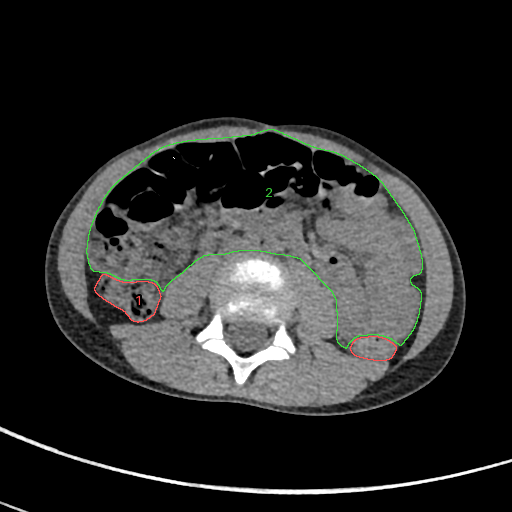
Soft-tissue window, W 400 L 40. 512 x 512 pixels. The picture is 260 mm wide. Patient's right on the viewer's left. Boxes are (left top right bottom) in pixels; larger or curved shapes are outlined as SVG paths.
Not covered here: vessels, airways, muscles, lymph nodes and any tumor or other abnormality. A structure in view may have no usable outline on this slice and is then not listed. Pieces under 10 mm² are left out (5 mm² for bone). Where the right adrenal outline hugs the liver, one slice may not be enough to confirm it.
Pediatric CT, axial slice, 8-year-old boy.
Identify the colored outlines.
1: large intestine
2: small intestine
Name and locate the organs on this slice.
[{"structure": "small intestine", "location": ["outline M267 129L336 152L359 164L383 183L404 213L415 233L422 269L410 279L421 292L419 314L413 330L401 345L388 337L368 334L355 337L346 348L341 346L336 339V300L332 292L299 258L289 255L259 250L204 255L163 291L150 279L124 280L90 268L87 240L98 207L110 188L151 153L176 142L250 135Z"]},
{"structure": "large intestine", "location": ["(94 274 161 322)", "(350 336 396 360)"]},
{"structure": "skeleton", "location": ["outline M218 314L222 326L221 338L240 358H249L273 345L275 335L282 325L294 350L293 352L285 351L288 355L287 358L266 360L257 365L240 384L236 381L232 365L222 355L204 348L202 346L207 341L206 339L203 341H198L197 339L198 335Z", "(228 301 248 311)", "(234 260 282 288)"]},
{"structure": "outer skin contour", "location": ["outline M222 117L243 118L271 128L308 125L337 132L397 168L424 193L453 240L465 288L459 339L446 365L430 382L397 401L365 411L338 415L286 413L240 403L186 399L142 387L95 363L63 334L48 303L45 264L52 230L67 203L98 168L124 150L181 125Z"]}]